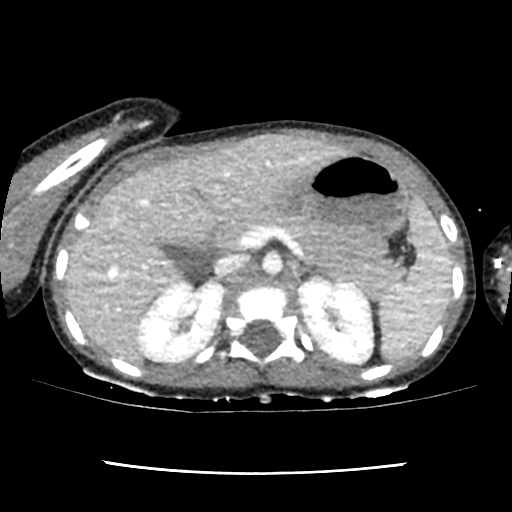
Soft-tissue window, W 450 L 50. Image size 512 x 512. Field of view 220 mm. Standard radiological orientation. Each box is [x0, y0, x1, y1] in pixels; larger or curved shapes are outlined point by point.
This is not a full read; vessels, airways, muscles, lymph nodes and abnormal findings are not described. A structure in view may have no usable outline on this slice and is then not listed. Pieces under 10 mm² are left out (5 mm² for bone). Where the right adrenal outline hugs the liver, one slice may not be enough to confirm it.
Axial CT, boy, younger than 2 years, with intravenous contrast.
Anatomy:
| Organ or tissue | Where |
|---|---|
| Liver | outline 266,133 322,142 345,148 351,153 320,165 265,205 242,215 215,221 206,236 184,240 155,236 152,239 154,247 177,271 179,278 157,294 135,326 135,342 143,364 130,363 99,346 74,317 65,292 65,278 72,244 90,225 105,191 123,176 148,164 203,154 |
| Right kidney | outline 179,280 196,288 210,281 223,285 223,302 217,325 208,343 183,361 159,362 148,359 138,345 138,325 155,300 |
| Gallbladder | [154, 237, 218, 286] |
| Pancreas | outline 260,210 265,210 275,222 291,226 343,249 390,260 397,270 398,283 382,296 372,298 351,279 324,277 311,268 294,237 284,228 274,225 261,225 245,232 233,250 219,247 214,234 220,224 |
| Spinal canal | [240, 320, 281, 358] |
| Stomach | outline 350,155 379,160 405,182 408,206 397,227 382,232 345,230 315,221 278,221 269,213 268,207 272,202 315,170 |
| Small intestine | outline 306,222 320,224 341,231 382,236 386,238 389,243 389,253 381,256 351,250 287,223 |
| Left kidney | outline 313,275 335,283 352,282 365,295 371,311 373,347 371,355 363,363 339,362 329,356 314,339 304,319 298,296 299,286 |
| Spleen | outline 415,194 421,197 432,214 449,248 451,295 443,316 423,345 406,359 387,362 382,357 379,305 385,295 407,278 417,260 409,227 410,206 |
| Skeleton | outline 99,139 104,140 105,144 97,155 86,165 59,183 43,191 35,193 34,192 36,187 53,170 72,154; [56, 249, 68, 279]; [65, 311, 85, 343]; [75, 213, 89, 229]; [111, 358, 141, 376]; [195, 346, 213, 362]; outline 259,287 279,288 285,293 286,303 282,309 281,316 283,318 295,316 297,319 293,329 293,341 296,347 303,352 304,355 300,361 296,361 291,356 280,356 273,360 264,361 285,339 274,322 269,319 253,319 245,324 240,333 237,335 232,334 226,319 228,317 241,318 243,316 239,311 237,299 243,292; [229, 341, 258, 361]; [300, 330, 312, 350]; [361, 365, 391, 380]; [422, 325, 442, 356]; [440, 215, 457, 242]; [452, 266, 463, 298] |
| Outer skin contour | outline 138,96 165,102 186,125 194,128 307,120 357,128 398,144 437,179 476,242 485,244 510,234 510,302 497,308 480,308 434,369 396,393 373,399 312,401 280,397 265,401 180,401 148,397 93,377 64,348 38,307 10,307 1,301 4,297 0,282 0,229 4,212 1,204 20,159 33,142 87,112 |